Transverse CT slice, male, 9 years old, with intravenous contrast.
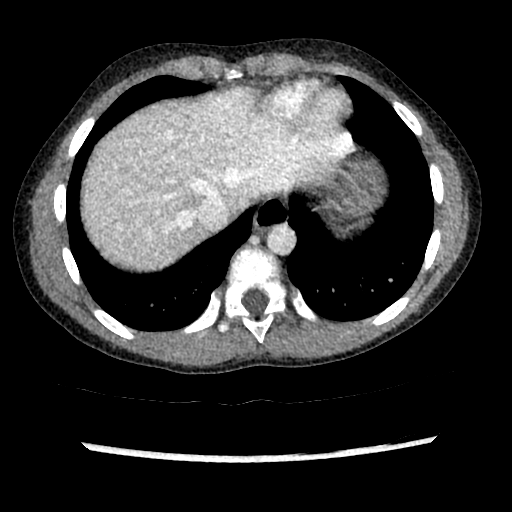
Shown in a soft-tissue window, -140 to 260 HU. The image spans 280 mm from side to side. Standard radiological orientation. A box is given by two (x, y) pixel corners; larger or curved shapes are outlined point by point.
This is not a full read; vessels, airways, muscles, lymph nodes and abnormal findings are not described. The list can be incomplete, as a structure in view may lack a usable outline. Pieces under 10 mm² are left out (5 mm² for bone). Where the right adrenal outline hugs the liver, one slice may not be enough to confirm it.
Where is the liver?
Outline (245, 86) (254, 87) (253, 105) (268, 120) (316, 138) (330, 138) (347, 132) (354, 148) (340, 160) (324, 186) (257, 196) (233, 220) (160, 269) (133, 272) (110, 262) (88, 237) (80, 212) (82, 179) (97, 143) (120, 122) (148, 105).
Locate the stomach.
Outline (354, 153) (369, 156) (379, 168) (385, 183) (384, 202) (378, 209) (365, 217) (348, 223) (335, 223) (322, 214) (317, 199) (320, 192) (333, 180) (342, 161).
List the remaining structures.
Spinal canal: outline (248, 290) (260, 290) (266, 293) (268, 297) (268, 302) (262, 311) (252, 312) (246, 309) (243, 305) (241, 300) (242, 295)
Right lung: outline (157, 76) (172, 76) (200, 84) (203, 88) (195, 93) (161, 97) (137, 107) (114, 123) (91, 146) (79, 178) (77, 194) (77, 212) (85, 240) (103, 262) (118, 272) (151, 277) (179, 264) (246, 211) (252, 212) (247, 238) (231, 254) (223, 278) (209, 293) (209, 300) (202, 311) (192, 321) (174, 329) (139, 329) (110, 314) (92, 296) (84, 282) (70, 246) (66, 196) (76, 155) (100, 117) (127, 90)
Left lung: outline (341, 77) (356, 80) (372, 90) (411, 131) (427, 165) (433, 199) (431, 232) (411, 284) (387, 306) (358, 319) (331, 319) (321, 315) (306, 302) (288, 274) (288, 259) (298, 243) (296, 230) (289, 223) (291, 200) (299, 200) (301, 204) (297, 208) (304, 208) (312, 214) (336, 244) (351, 247) (372, 231) (392, 198) (392, 179) (383, 159) (366, 143) (355, 138) (354, 102)
Heart: outline (298, 73) (323, 74) (339, 81) (351, 102) (351, 113) (340, 131) (325, 137) (310, 135) (284, 126) (259, 111) (255, 96) (266, 80)
Esophagus: outline (269, 196) (279, 196) (284, 199) (289, 211) (288, 218) (283, 225) (274, 227) (264, 235) (259, 235) (254, 232) (252, 228) (253, 216) (259, 204)
Spleen: outline (372, 216) (373, 220) (366, 229) (346, 240) (339, 240) (333, 237) (326, 225) (327, 223) (331, 223) (337, 226) (345, 226) (354, 224)
Skeleton: outline (60, 185) (62, 185) (65, 189) (65, 213) (62, 219) (58, 219) (54, 212) (54, 193); (62, 249)-(79, 282); outline (88, 119) (91, 119) (93, 121) (92, 126) (79, 148) (75, 153) (71, 155) (68, 152) (70, 142) (77, 129) (83, 122); outline (98, 310) (105, 312) (120, 323) (131, 334) (131, 337) (122, 337) (107, 328) (96, 317) (95, 312); outline (212, 296) (214, 296) (219, 302) (217, 314) (213, 322) (203, 329) (192, 332) (186, 331) (186, 329) (205, 312); (220, 324)-(226, 331); outline (245, 250) (259, 251) (271, 258) (274, 271) (269, 279) (277, 282) (284, 291) (284, 307) (282, 310) (272, 314) (271, 322) (262, 340) (259, 340) (245, 325) (244, 319) (240, 315) (230, 316) (226, 311) (226, 294) (231, 284) (232, 267) (238, 256) with a hole (255, 284) (262, 287) (269, 296) (266, 307) (267, 316) (259, 322) (254, 322) (247, 318) (247, 312) (240, 300) (242, 293); (230, 71)-(238, 77); (294, 296)-(313, 318); outline (402, 298) (406, 298) (407, 303) (396, 316) (381, 324) (376, 324) (374, 322) (375, 318) (384, 310); outline (396, 103) (405, 106) (415, 116) (421, 127) (420, 133) (415, 133) (398, 114) (394, 107); outline (436, 231) (439, 233) (439, 247) (433, 262) (430, 266) (426, 267) (426, 249) (431, 236); outline (432, 166) (435, 166) (441, 175) (443, 184) (443, 197) (441, 201) (437, 201) (435, 199) (432, 191) (432, 184) (430, 179) (430, 169)
Outer skin contour: outline (286, 38) (332, 40) (369, 54) (424, 100) (460, 141) (477, 175) (481, 215) (473, 253) (456, 283) (432, 311) (395, 337) (357, 355) (319, 365) (262, 365) (221, 373) (179, 373) (118, 359) (78, 340) (33, 298) (22, 277) (14, 245) (13, 220) (18, 192) (45, 141) (89, 84) (107, 66) (134, 50) (172, 42) (237, 45)